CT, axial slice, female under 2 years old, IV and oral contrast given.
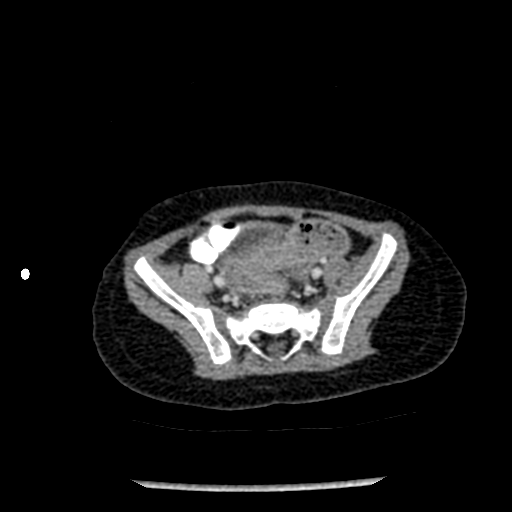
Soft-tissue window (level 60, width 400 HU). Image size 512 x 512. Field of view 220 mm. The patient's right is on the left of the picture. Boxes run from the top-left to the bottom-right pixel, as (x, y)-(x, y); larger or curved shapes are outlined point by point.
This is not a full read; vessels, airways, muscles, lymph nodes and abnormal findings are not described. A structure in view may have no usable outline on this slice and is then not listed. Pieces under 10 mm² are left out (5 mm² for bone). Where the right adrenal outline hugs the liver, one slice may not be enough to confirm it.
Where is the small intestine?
Outline (225, 219) (237, 219) (243, 222) (241, 230) (220, 251) (212, 263) (204, 263) (193, 260) (189, 252) (190, 241) (209, 225).
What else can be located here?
Urinary bladder: outline (254, 221) (283, 223) (287, 226) (287, 230) (282, 239) (277, 243) (263, 245) (246, 253) (233, 255) (220, 263) (217, 263) (216, 261) (218, 256) (243, 230) (244, 225) (248, 222)
Rectum: outline (234, 270) (244, 270) (251, 274) (257, 275) (280, 274) (286, 280) (288, 290) (285, 294) (281, 296) (257, 292) (237, 291) (235, 289) (231, 275)
Large intestine: outline (313, 217) (331, 220) (345, 229) (350, 241) (350, 250) (346, 255) (323, 256) (313, 265) (292, 266) (266, 273) (255, 273) (234, 267) (233, 263) (239, 256) (280, 243) (293, 223)
Skeleton: outline (141, 257) (145, 259) (150, 267) (177, 295) (194, 307) (208, 308) (211, 311) (215, 328) (229, 347) (230, 358) (227, 361) (221, 364) (214, 363) (206, 343) (192, 323) (179, 310) (159, 296) (139, 275) (134, 266); outline (282, 303) (294, 306) (299, 313) (307, 313) (316, 309) (320, 314) (319, 324) (313, 337) (303, 340) (295, 351) (289, 354) (299, 341) (301, 335) (293, 327) (277, 333) (255, 329) (247, 338) (259, 353) (255, 352) (246, 343) (238, 343) (231, 335) (226, 324) (226, 320) (229, 317) (241, 321) (248, 316) (252, 308) (262, 304); outline (384, 234) (390, 235) (395, 240) (395, 250) (381, 275) (355, 309) (344, 336) (341, 351) (339, 353) (328, 354) (322, 350) (322, 341) (333, 318) (336, 299) (349, 294) (364, 278) (380, 249)
Outer skin contour: outline (272, 180) (308, 182) (363, 196) (403, 212) (425, 228) (453, 261) (465, 287) (463, 325) (450, 354) (428, 373) (401, 383) (324, 401) (236, 411) (167, 403) (142, 395) (121, 383) (98, 353) (92, 312) (104, 269) (132, 226) (156, 203) (187, 190)